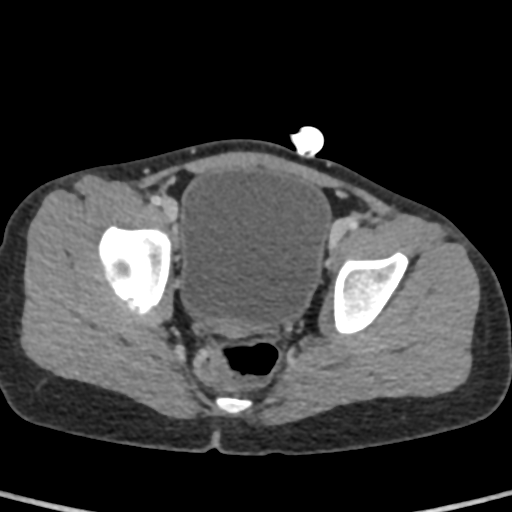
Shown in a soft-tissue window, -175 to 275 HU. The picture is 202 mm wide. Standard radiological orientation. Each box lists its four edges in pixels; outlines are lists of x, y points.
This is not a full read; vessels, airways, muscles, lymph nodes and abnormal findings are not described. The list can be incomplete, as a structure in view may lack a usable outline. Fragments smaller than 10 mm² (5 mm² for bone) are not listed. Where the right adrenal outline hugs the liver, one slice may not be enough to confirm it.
CT, axial slice, female, 7 years old, with contrast.
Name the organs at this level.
Urinary bladder, rectum and uterus and cervix.
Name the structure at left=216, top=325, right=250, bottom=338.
Uterus and cervix.
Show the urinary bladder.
Outline (228, 168) (264, 169) (299, 178) (318, 189) (329, 205) (329, 224) (311, 297) (298, 315) (275, 325) (240, 326) (209, 321) (191, 312) (182, 300) (180, 218) (185, 190) (198, 176); 31.8 cm².
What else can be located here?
- Rectum: outline (258, 339) (273, 341) (281, 354) (275, 373) (262, 387) (245, 391) (225, 391) (204, 383) (194, 372) (194, 357) (201, 347) (215, 342) (244, 343); 5.9 cm²
- Bones: outline (112, 226) (124, 230) (155, 229) (165, 234) (169, 240) (167, 279) (158, 302) (145, 313) (139, 313) (137, 307) (131, 309) (128, 302) (116, 294) (106, 277) (99, 245) (104, 233); left=217, top=398, right=250, bottom=411; outline (398, 252) (406, 257) (407, 264) (380, 311) (362, 329) (352, 333) (340, 332) (335, 325) (334, 292) (338, 274) (344, 264) (348, 260) (385, 259)
- Skin surface: outline (232, 138) (265, 140) (306, 160) (321, 158) (338, 162) (431, 208) (452, 222) (483, 255) (510, 297) (510, 301) (506, 301) (511, 317) (511, 385) (507, 393) (510, 397) (486, 417) (466, 427) (421, 439) (341, 453) (259, 457) (176, 453) (96, 441) (35, 425) (1, 403) (0, 242) (4, 228) (1, 224) (31, 192) (71, 172)